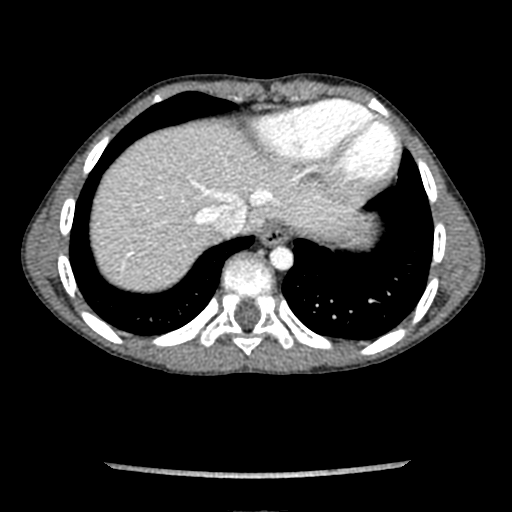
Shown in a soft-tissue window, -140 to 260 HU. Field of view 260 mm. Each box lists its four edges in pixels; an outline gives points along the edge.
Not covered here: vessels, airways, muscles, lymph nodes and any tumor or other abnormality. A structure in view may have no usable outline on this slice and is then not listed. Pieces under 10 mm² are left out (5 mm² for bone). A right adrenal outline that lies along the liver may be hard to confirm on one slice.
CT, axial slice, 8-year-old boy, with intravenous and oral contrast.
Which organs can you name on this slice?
Right lung, liver, spinal canal, heart, esophagus and left lung.
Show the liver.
Outline (216, 118) (242, 124) (258, 150) (272, 162) (329, 190) (355, 207) (380, 213) (384, 226) (375, 248) (366, 253) (339, 251) (298, 234) (282, 223) (273, 223) (255, 233) (228, 238) (206, 247) (194, 258) (183, 276) (165, 290) (135, 292) (109, 283) (96, 265) (89, 233) (92, 206) (105, 175) (118, 157) (138, 140) (181, 124).
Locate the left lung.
Outline (405, 152) (409, 153) (419, 173) (433, 229) (431, 257) (423, 290) (407, 314) (378, 335) (355, 338) (318, 333) (292, 310) (282, 290) (284, 280) (294, 265) (295, 241) (307, 240) (339, 257) (371, 255) (387, 236) (389, 221) (381, 209) (370, 204) (398, 184) (398, 172).
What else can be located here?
- Right lung: outline (184, 92) (199, 92) (226, 100) (232, 106) (224, 111) (205, 113) (152, 129) (125, 146) (103, 170) (91, 194) (87, 214) (87, 246) (97, 275) (120, 292) (156, 296) (175, 288) (210, 249) (238, 238) (251, 241) (246, 247) (224, 252) (215, 289) (203, 308) (188, 321) (157, 333) (136, 333) (106, 320) (86, 300) (70, 260) (74, 214) (90, 173) (118, 134) (152, 106)
- Spinal canal: outline (244, 300) (251, 300) (257, 305) (261, 311) (260, 319) (256, 324) (251, 327) (242, 327) (236, 321) (234, 316) (234, 311) (236, 307) (239, 303)
- Heart: outline (324, 100) (342, 100) (359, 106) (389, 125) (397, 135) (397, 166) (383, 186) (365, 190) (329, 185) (266, 154) (251, 140) (249, 121) (253, 116)
- Esophagus: left=264, top=226, right=287, bottom=244
- Bones: outline (61, 256) (67, 259) (75, 281) (75, 288) (72, 294) (70, 294) (66, 290) (60, 277) (58, 270) (58, 260); left=60, top=200, right=73, bottom=233; outline (84, 314) (90, 314) (106, 324) (119, 338) (120, 341) (118, 343) (110, 341) (92, 329) (84, 320); left=84, top=138, right=107, bottom=171; outline (212, 299) (214, 299) (217, 303) (216, 312) (192, 338) (175, 345) (159, 345) (156, 343) (157, 338) (177, 330) (194, 319) (208, 305); outline (242, 266) (248, 273) (258, 266) (263, 273) (267, 274) (269, 287) (259, 294) (270, 296) (274, 300) (273, 312) (277, 317) (283, 301) (304, 326) (324, 338) (329, 345) (312, 347) (302, 343) (284, 321) (281, 322) (292, 339) (290, 347) (284, 347) (278, 337) (269, 331) (257, 334) (254, 329) (261, 317) (260, 307) (254, 295) (245, 293) (239, 296) (233, 311) (233, 318) (240, 330) (238, 332) (224, 331) (211, 344) (205, 345) (201, 341) (202, 332) (223, 311) (223, 298) (237, 293) (226, 285) (226, 273) (231, 272) (235, 275); left=234, top=337, right=259, bottom=353; outline (398, 330) (403, 331) (403, 336) (394, 344) (375, 353) (363, 352) (365, 348) (381, 337); left=370, top=99, right=386, bottom=114; outline (432, 280) (437, 281) (437, 288) (435, 294) (424, 314) (416, 321) (414, 317) (416, 314) (418, 303); left=420, top=162, right=436, bottom=200; left=434, top=225, right=445, bottom=261
- Skin surface: outline (299, 73) (340, 76) (378, 92) (414, 126) (459, 191) (479, 230) (485, 260) (477, 289) (451, 320) (402, 353) (356, 369) (290, 375) (181, 375) (116, 357) (74, 332) (50, 312) (24, 273) (22, 240) (34, 212) (60, 171) (101, 125) (148, 88) (173, 78) (199, 74) (269, 78)